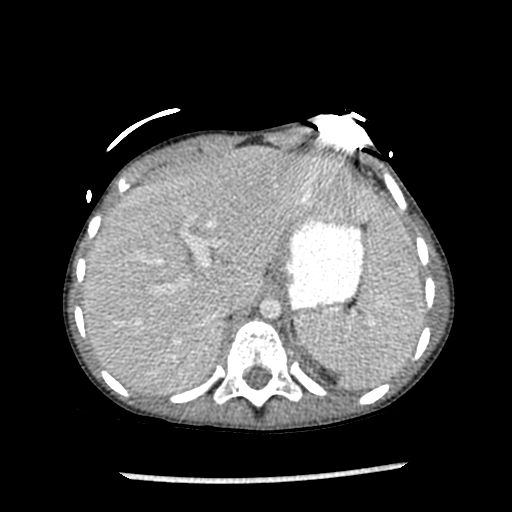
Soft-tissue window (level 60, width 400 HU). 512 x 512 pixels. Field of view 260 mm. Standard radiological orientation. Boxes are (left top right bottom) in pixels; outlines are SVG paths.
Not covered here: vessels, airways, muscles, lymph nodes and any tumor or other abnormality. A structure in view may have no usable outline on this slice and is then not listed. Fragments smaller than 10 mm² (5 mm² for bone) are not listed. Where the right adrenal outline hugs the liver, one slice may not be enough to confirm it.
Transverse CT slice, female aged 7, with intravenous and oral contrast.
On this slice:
| Structure | Location |
|---|---|
| Vertebral canal | (245 368 270 386) |
| Liver | outline M250 148L286 150L337 162L361 179L385 206L372 216L359 220L321 213L297 219L266 267L263 287L257 298L223 320L219 353L210 376L195 387L175 393L149 394L133 390L102 365L86 327L83 285L96 236L114 206L162 168L195 156Z |
| Spleen | outline M385 211L396 216L415 253L424 301L423 321L413 353L397 373L371 387L348 389L323 369L299 338L293 323L306 314L346 311L356 306L368 272V229L372 220Z |
| Stomach | outline M313 215L348 220L363 227L366 237L365 278L353 305L291 316L282 284L273 275V269L292 226Z |
| Bone | (75 306 85 336); (76 258 85 281); (88 216 100 237); (101 371 128 396); (118 178 129 192); outline M255 320L270 325L276 332L286 355L287 373L301 392L298 400H291L275 393L259 406L242 395L218 403L214 395L225 376L218 377L203 393L191 400L179 403L171 400L172 396L205 383L218 365L226 374L227 357L238 330Z with a hole M259 363L271 370L272 378L265 387L255 390L242 379V373L252 364Z; outline M294 362H297L298 367L324 390V395L321 396L311 392L294 374L290 372V368Z; (359 384 388 404); (384 174 405 209); (413 328 429 359); (417 237 428 264); (425 278 434 307) |
| Body surface (skin) | outline M328 114H348L362 123L376 151L419 206L447 260L453 283V320L447 339L428 370L400 398L368 417L333 427L289 433H239L183 427L137 415L110 400L88 378L74 354L64 324L62 301L66 270L78 235L97 199L114 176L138 154L180 134L209 129H261Z |